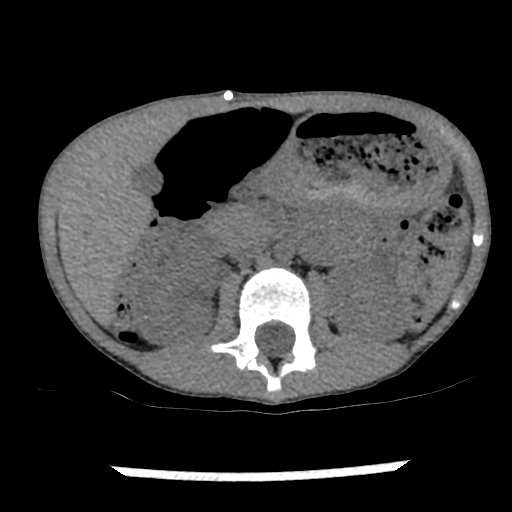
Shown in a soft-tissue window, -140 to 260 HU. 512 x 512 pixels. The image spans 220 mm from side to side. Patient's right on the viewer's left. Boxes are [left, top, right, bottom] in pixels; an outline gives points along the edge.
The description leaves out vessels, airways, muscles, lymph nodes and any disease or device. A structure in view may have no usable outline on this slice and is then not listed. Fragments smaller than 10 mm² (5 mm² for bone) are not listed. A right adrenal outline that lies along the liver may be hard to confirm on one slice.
Axial CT, male, 6 years old.
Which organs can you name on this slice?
Liver, large intestine, gallbladder, right kidney, small intestine, duodenum, pancreas, spinal canal, stomach, left kidney and spleen.
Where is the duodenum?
At [192, 233, 223, 252]; [304, 229, 328, 250].
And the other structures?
- Liver: outline 245,102 287,102 301,105 303,109 288,111 272,105 248,104 196,115 167,137 149,161 142,161 129,169 129,183 148,199 150,211 117,285 113,317 108,325 102,324 72,289 60,252 59,210 72,166 93,144 135,124 196,108
- Large intestine: outline 244,106 266,106 290,113 293,124 289,134 263,165 239,183 227,200 208,212 144,275 134,304 137,339 128,343 118,340 109,330 116,314 118,288 150,219 150,196 163,187 163,180 153,163 155,155 191,119; outline 451,190 462,195 471,216 467,251 462,260 444,264 430,278 427,297 433,317 422,331 411,333 407,330 406,310 395,280 395,271 418,220
- Gallbladder: [130, 163, 161, 192]
- Right kidney: outline 197,258 213,258 230,267 212,293 211,327 205,333 179,343 158,345 150,342 142,333 137,318 138,302 146,278 165,266
- Small intestine: outline 202,222 205,231 199,231 191,237 191,247 197,252 205,254 211,254 224,249 226,255 222,257 187,257 166,263 155,268 160,262 174,251 190,233 197,229; outline 261,168 261,189 269,198 283,205 299,207 328,201 352,201 385,216 413,217 413,230 393,272 390,274 350,259 333,265 312,263 297,252 290,239 276,240 268,216 250,203 237,201 234,197 234,189 with a hole 314,227 324,229 330,236 327,247 318,252 308,251 302,242 304,234
- Pancreas: outline 234,203 245,203 260,211 269,222 272,232 271,241 265,247 243,257 233,257 226,248 224,239 219,234 208,230 205,226 206,219 212,211
- Spinal canal: [255, 321, 294, 357]
- Stomach: outline 329,109 379,110 423,124 440,142 451,163 451,179 444,192 425,208 399,216 383,213 354,199 288,204 270,196 263,188 264,173 295,125 312,112
- Left kidney: outline 345,262 358,263 379,271 395,285 403,307 405,327 393,341 383,343 346,335 332,320 326,282 329,273
- Spleen: outline 455,263 460,263 462,265 461,272 451,293 442,306 436,311 430,299 430,287 432,281 440,270 446,266
- Skeleton: outline 271,268 281,268 292,273 301,280 307,291 307,332 314,348 315,362 311,369 292,370 281,375 282,367 294,360 294,329 273,318 259,324 254,333 258,349 255,360 258,366 265,367 269,375 279,378 280,387 274,390 268,390 268,380 259,370 247,366 242,369 237,365 234,355 212,349 213,345 226,344 239,335 242,291 253,276; [452, 302, 458, 307]; [473, 235, 482, 245]
- Outer skin contour: outline 208,92 363,92 391,96 438,112 469,141 483,171 489,202 491,237 485,267 461,314 406,369 366,389 287,405 188,397 137,377 97,349 74,326 52,290 40,251 38,202 50,165 69,142 109,116 164,98